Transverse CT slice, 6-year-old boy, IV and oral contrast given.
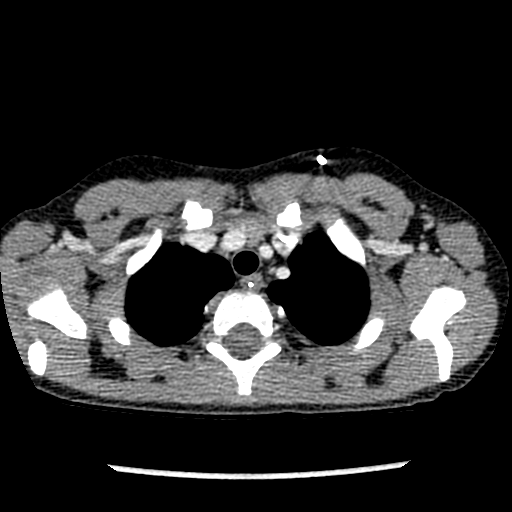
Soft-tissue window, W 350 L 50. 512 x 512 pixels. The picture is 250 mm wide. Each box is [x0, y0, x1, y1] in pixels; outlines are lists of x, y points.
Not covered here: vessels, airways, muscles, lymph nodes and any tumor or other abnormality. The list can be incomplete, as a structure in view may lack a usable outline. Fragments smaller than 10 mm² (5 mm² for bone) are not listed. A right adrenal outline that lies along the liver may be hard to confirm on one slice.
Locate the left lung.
Outline 313,234 327,239 341,255 355,263 365,279 365,316 359,326 338,343 319,343 309,337 290,320 284,307 268,294 273,282 287,280 292,275 292,253; area 16.9 cm².
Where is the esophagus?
At [240, 273, 263, 290].
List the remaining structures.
- Right lung: outline 171,244 222,258 228,264 233,282 226,289 217,290 203,304 199,328 190,337 161,345 144,336 130,322 126,298 134,276; area 17.0 cm²
- Vertebral canal: [224, 324, 263, 361]
- Bone: outline 56,290 62,291 69,306 83,320 86,327 85,337 77,338 66,335 53,324 33,317 29,314 28,308 32,304; [28, 341, 47, 374]; [109, 318, 129, 344]; outline 157,230 159,230 161,241 154,253 139,268 132,273 128,273 126,271 126,266 129,260 135,254 146,247 148,242; [182, 201, 212, 227]; outline 212,341 220,344 226,350 229,356 239,361 251,359 267,345 267,342 277,344 280,350 274,356 266,360 258,368 252,378 252,384 250,387 251,391 248,395 246,395 238,392 238,382 232,371 219,358 206,348 206,346; [213, 294, 273, 336]; [277, 202, 301, 227]; outline 339,219 360,244 364,253 363,262 353,259 340,251 328,234 328,228; outline 373,319 378,319 382,322 381,330 378,336 369,345 362,348 357,348 356,346 360,341 364,326; outline 445,287 460,291 465,298 465,303 443,325 443,334 452,347 452,360 448,378 441,380 439,378 435,346 426,337 418,338 412,332 411,324 432,292
- Body surface (skin): outline 339,146 357,147 379,154 426,187 459,205 483,227 510,267 510,300 497,338 485,363 466,384 433,401 386,413 245,416 186,416 86,406 50,395 36,384 20,355 1,303 2,224 50,200 101,165 127,155 156,155 198,164 240,167 303,150